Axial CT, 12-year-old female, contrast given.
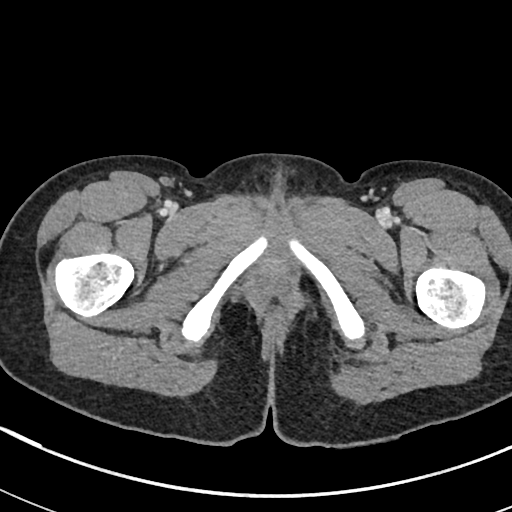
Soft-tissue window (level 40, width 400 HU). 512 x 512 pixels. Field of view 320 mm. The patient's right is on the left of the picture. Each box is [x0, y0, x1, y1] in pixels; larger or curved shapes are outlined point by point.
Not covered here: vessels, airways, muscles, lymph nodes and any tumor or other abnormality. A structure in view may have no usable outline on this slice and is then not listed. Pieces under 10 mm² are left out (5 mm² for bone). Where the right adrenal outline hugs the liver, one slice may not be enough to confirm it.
Outlined structures:
Upper right femur: outline 99,253 122,256 132,265 134,276 119,299 95,315 82,316 70,310 60,298 55,285 56,267 66,258
Upper left femur: outline 429,268 458,270 482,280 485,285 483,308 472,324 461,328 445,327 420,309 415,293 416,280 423,271
Remaining bones: outline 261,237 266,241 265,247 224,291 213,309 209,327 206,332 196,341 188,339 182,333 182,329 184,320 189,312 213,288 230,262; outline 293,240 320,261 335,278 363,323 363,333 359,337 352,339 344,333 327,292 291,248 290,242
Body surface (skin): outline 257,153 307,156 348,178 398,160 441,162 475,172 510,194 510,401 465,419 434,425 372,445 345,449 302,447 265,430 231,445 214,447 103,425 35,395 1,371 1,230 41,184 70,166 107,156 158,156 172,160 195,174 204,174 235,158